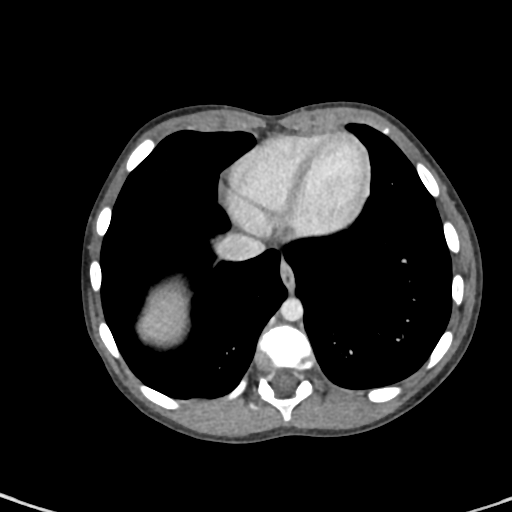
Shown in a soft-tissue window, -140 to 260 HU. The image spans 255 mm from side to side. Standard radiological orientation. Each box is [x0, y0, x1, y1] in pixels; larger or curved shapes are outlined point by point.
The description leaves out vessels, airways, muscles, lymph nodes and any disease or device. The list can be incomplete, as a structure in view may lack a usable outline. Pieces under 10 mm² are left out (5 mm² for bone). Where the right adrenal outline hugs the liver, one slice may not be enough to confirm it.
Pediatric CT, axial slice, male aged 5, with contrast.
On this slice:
| Organ or tissue | Where |
|---|---|
| Right lung | outline 182,130 245,132 253,137 254,143 224,167 217,178 215,202 223,211 228,226 206,238 213,256 211,268 221,262 244,262 267,250 275,250 279,254 279,278 287,292 261,329 253,356 239,382 230,391 216,397 172,397 147,385 120,352 102,306 100,254 118,195 130,173 166,137 with a hole 174,267 185,267 194,275 194,328 190,341 183,348 167,354 155,354 139,344 131,324 147,283 |
| Liver | [138, 279, 187, 346] |
| Heart | outline 335,131 354,136 365,148 369,162 368,194 348,224 321,234 267,239 246,233 232,223 218,196 220,178 228,167 270,136 305,138 |
| Spinal canal | [271, 370, 297, 396] |
| Esophagus | [280, 261, 293, 289] |
| Left lung | outline 351,124 364,124 386,136 409,161 433,199 451,261 449,318 425,360 398,381 357,389 335,383 322,370 304,326 304,304 296,293 296,276 284,255 286,247 293,242 329,238 346,232 360,217 370,197 372,165 368,148 349,129 |
| Bones | [90, 262, 101, 290]; [96, 208, 110, 235]; [99, 323, 118, 357]; outline 146,140 150,140 153,143 153,147 148,154 132,169 128,170 126,165 129,157 133,151; [141, 386, 177, 409]; [229, 381, 245, 398]; outline 262,378 272,389 274,394 273,396 279,400 293,398 296,395 297,388 305,380 311,385 311,392 291,409 290,418 285,420 281,411 277,407 263,399 258,392 260,380; [259, 325, 311, 368]; [369, 387, 399, 402]; [417, 164, 438, 195]; [428, 332, 452, 367]; [444, 223, 459, 252]; [452, 275, 463, 303] |
| Skin surface | outline 323,102 355,102 389,114 420,142 449,180 469,216 481,257 481,302 471,339 455,367 431,393 395,419 367,431 334,437 296,435 251,443 223,443 191,437 171,429 146,415 123,394 88,331 82,297 82,258 86,229 96,200 131,138 162,114 199,105 232,106 274,114 |